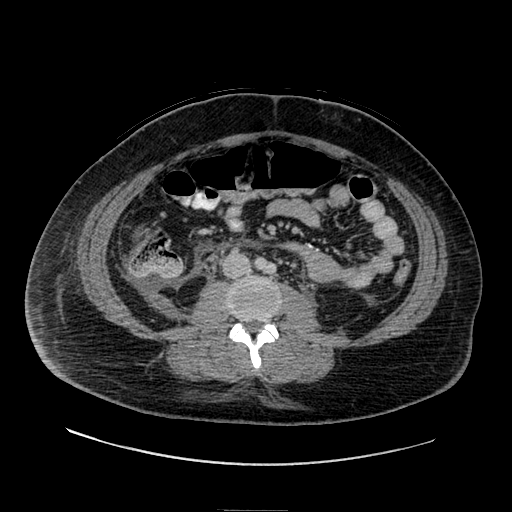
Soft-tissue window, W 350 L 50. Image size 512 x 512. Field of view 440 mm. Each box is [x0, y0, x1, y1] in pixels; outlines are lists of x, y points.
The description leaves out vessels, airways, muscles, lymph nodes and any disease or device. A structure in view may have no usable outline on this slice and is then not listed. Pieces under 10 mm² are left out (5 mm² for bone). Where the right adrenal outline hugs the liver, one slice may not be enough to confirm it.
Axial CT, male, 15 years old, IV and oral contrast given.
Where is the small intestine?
Outline 175,169 184,169 199,188 206,187 215,191 223,205 242,206 241,222 243,229 241,231 231,231 217,212 211,213 202,209 184,206 169,196 163,190 161,183 165,174; outline 357,173 366,174 373,180 377,188 375,197 383,205 385,214 395,221 397,234 403,240 403,251 393,259 393,269 389,273 377,274 362,287 353,288 338,281 314,280 308,275 302,257 281,244 305,244 332,257 344,268 354,267 360,255 373,257 382,253 384,240 372,233 372,222 360,214 360,203 351,198 342,206 328,205 321,211 319,228 288,215 267,218 266,207 278,198 310,201 328,196 334,184 344,184 351,175.
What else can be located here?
- Large intestine: outline 147,224 158,225 166,232 169,238 169,249 183,262 183,268 179,275 167,278 151,270 142,276 137,276 128,271 126,267 126,253 132,246 132,236 137,228; outline 264,139 290,140 312,146 336,158 343,170 332,182 305,195 265,198 248,203 223,201 216,190 199,185 189,173 190,163 201,156; outline 403,259 408,260 411,263 411,267 402,285 398,287 392,282 392,278 399,269 399,262
- Bones: outline 236,324 239,324 242,327 242,329 250,337 251,342 254,345 257,342 258,334 265,328 264,327 267,324 273,325 277,331 278,336 272,342 265,342 258,348 257,351 260,358 260,364 256,368 254,367 251,361 249,348 243,342 234,341 229,336 230,331
- Skin surface: outline 229,92 288,93 327,98 355,106 398,130 443,177 473,232 482,276 471,353 463,373 451,387 396,411 341,423 217,423 161,417 117,405 63,381 42,362 26,325 24,295 34,250 63,196 87,168 137,127 177,106